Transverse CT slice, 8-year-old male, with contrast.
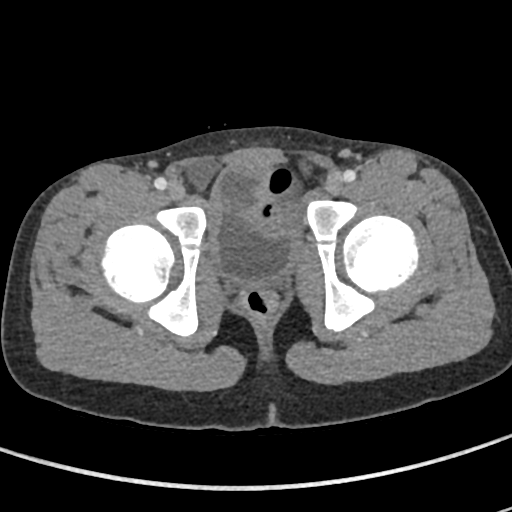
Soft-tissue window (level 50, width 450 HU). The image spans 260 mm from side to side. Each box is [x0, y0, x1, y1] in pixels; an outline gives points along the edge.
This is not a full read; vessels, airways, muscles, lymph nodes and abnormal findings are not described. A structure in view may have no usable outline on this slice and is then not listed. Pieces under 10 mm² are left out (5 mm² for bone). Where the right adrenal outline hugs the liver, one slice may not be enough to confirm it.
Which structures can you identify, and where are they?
[{"structure": "head of the right femur", "location": ["outline 131,224 144,224 155,229 166,239 174,255 166,289 157,297 145,302 127,301 114,294 108,287 101,268 101,255 109,236 117,229"]},
{"structure": "bladder", "location": ["outline 230,167 263,172 254,201 254,221 267,230 285,233 291,243 293,259 290,268 265,283 232,283 220,274 212,258 211,195 221,172"]},
{"structure": "rectum", "location": ["[237, 289, 280, 325]"]},
{"structure": "large bowel", "location": ["outline 277,166 283,166 293,171 303,186 300,202 303,236 299,241 293,241 286,231 260,225 256,219 256,201 267,171", "[299, 158, 313, 180]"]},
{"structure": "head of the left femur", "location": ["outline 375,215 398,218 413,230 418,262 413,275 403,284 385,291 368,292 348,277 342,245 347,233 356,224"]},
{"structure": "remaining bones", "location": ["outline 184,207 200,208 205,217 205,228 199,243 194,281 197,326 192,333 179,335 153,319 149,311 153,305 175,290 184,276 180,240 158,220 157,215 163,210", "outline 317,200 347,202 355,207 354,214 335,235 333,255 335,273 342,283 373,303 373,308 369,312 338,331 328,328 324,321 326,309 324,271 318,252 319,242 308,222 308,206"]},
{"structure": "body surface (skin)", "location": ["outline 257,126 296,127 345,138 396,144 431,155 455,169 480,198 510,255 510,371 469,391 407,411 317,429 160,429 75,411 24,390 1,362 1,289 18,229 35,199 58,179 99,160 154,150 206,132"]}]